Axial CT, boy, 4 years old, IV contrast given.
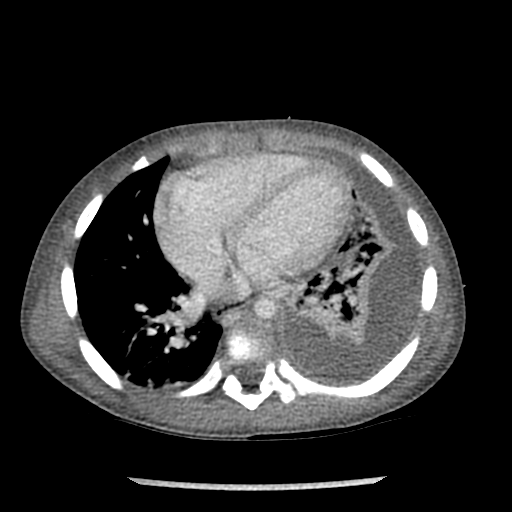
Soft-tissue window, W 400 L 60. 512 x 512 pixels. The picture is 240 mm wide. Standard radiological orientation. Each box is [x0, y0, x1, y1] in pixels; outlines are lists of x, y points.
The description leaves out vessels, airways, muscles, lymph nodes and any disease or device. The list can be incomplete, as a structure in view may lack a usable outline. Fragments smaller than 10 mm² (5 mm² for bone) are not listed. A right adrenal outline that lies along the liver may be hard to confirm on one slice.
Anatomy:
| Label | Position |
|---|---|
| Spinal canal | [235, 362, 263, 384] |
| Right lung | outline 162,159 167,162 157,183 151,215 150,218 144,212 141,223 146,229 151,226 162,258 186,289 170,295 168,304 160,312 151,310 144,301 133,303 131,309 143,322 133,332 125,355 129,354 142,332 145,337 166,337 159,353 167,359 174,350 193,347 201,333 197,326 206,324 208,320 221,332 211,358 193,379 172,375 159,379 140,377 129,367 117,370 90,339 78,306 80,298 74,268 86,231 104,201 122,182 |
| Heart | outline 250,153 289,153 331,162 342,172 349,186 349,208 337,241 322,260 259,293 231,301 214,301 194,290 167,261 156,232 156,197 166,175 176,168 193,162 |
| Esophagus | [211, 299, 251, 319] |
| Skeleton | [61, 267, 76, 316]; outline 98,195 101,196 99,206 85,230 77,237 75,235 75,228 78,219 86,206; outline 80,340 85,340 88,342 110,367 119,380 119,388 111,386 93,370 82,353 80,348; [133, 157, 148, 169]; outline 216,362 219,363 221,375 216,383 210,389 195,395 180,395 181,392 190,388 201,380; outline 270,362 274,365 274,372 277,377 284,384 289,384 291,386 295,394 293,399 286,403 282,400 280,393 277,390 273,390 254,409 251,410 225,392 223,388 224,382 229,375 232,375 239,382 241,387 240,391 243,394 259,394 261,392 260,383 264,377 266,366; [228, 329, 264, 360]; outline 415,338 418,339 416,348 401,371 389,383 376,392 366,396 344,397 318,392 300,394 296,387 279,371 280,360 283,359 301,376 319,385 336,388 359,385 373,377; [360, 154, 392, 186]; outline 409,209 414,210 425,225 427,232 427,242 425,245 421,244 416,239 410,228 407,219 407,212; [421, 267, 437, 310] |
| Outer skin contour | outline 272,118 327,122 364,136 388,153 427,196 453,246 465,301 463,337 445,373 414,401 359,425 232,441 182,437 127,423 58,381 26,345 20,312 26,279 38,243 70,190 108,156 158,130 206,121 |